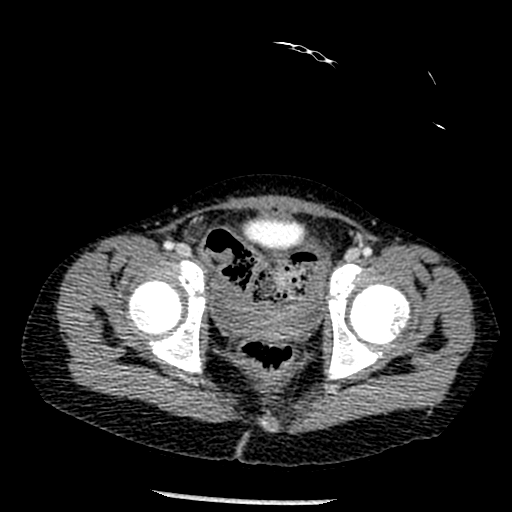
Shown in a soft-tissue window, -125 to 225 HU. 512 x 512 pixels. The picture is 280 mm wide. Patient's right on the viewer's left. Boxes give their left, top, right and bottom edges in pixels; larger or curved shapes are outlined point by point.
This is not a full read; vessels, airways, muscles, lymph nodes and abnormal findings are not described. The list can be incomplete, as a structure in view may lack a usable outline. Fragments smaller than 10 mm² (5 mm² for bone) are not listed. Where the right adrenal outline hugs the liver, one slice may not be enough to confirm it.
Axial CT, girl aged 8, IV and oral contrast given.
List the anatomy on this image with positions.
Small intestine at left=244, top=219, right=302, bottom=248. Large intestine: outline (213, 227) (231, 230) (248, 246) (263, 252) (286, 250) (308, 238) (328, 249) (330, 261) (323, 291) (322, 316) (307, 336) (293, 339) (259, 332) (232, 335) (219, 325) (212, 303) (212, 281) (200, 252) (205, 233). The rectum is at outline (250, 335) (276, 336) (292, 342) (301, 353) (299, 366) (291, 375) (274, 383) (263, 382) (251, 376) (237, 364) (234, 358) (236, 346) (240, 340). The right femoral head is at left=129, top=282, right=179, bottom=332. The left femoral head is at outline (374, 284) (381, 284) (396, 290) (406, 299) (408, 304) (408, 315) (402, 330) (394, 338) (386, 342) (372, 342) (364, 339) (352, 323) (351, 313) (357, 297) (365, 288). Other bones at outline (185, 260) (194, 263) (202, 271) (203, 276) (203, 290) (201, 292) (198, 289) (194, 293) (196, 297) (201, 296) (205, 301) (198, 334) (199, 371) (190, 371) (172, 365) (158, 357) (153, 352) (150, 344) (151, 341) (156, 342) (163, 340) (164, 337) (172, 336) (173, 334) (171, 333) (184, 324) (188, 317) (190, 296) (178, 278) (183, 271) (181, 263); outline (346, 264) (354, 264) (361, 270) (352, 280) (353, 287) (345, 298) (344, 323) (358, 342) (373, 353) (381, 352) (381, 356) (352, 374) (332, 378) (329, 370) (334, 338) (332, 319) (328, 307) (329, 301) (336, 297) (330, 292) (330, 282) (333, 273). Skin surface at outline (247, 174) (285, 174) (325, 184) (383, 220) (438, 247) (480, 283) (495, 314) (496, 340) (469, 396) (437, 434) (370, 457) (334, 465) (249, 465) (196, 459) (146, 447) (75, 419) (53, 407) (43, 397) (24, 363) (22, 335) (36, 297) (56, 266) (84, 244) (115, 228) (158, 212) (210, 184).